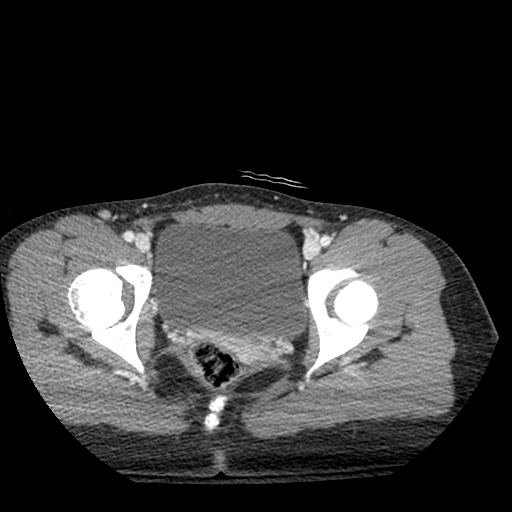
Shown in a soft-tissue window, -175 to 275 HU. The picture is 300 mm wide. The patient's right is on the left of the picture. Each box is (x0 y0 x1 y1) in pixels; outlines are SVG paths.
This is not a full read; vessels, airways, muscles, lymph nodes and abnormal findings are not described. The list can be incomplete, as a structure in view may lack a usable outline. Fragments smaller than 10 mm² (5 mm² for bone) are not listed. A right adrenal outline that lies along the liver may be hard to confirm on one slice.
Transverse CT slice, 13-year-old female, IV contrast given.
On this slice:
Right femoral head: outline M96 268L108 270L121 280V296L126 306L123 315L111 326L91 329L81 324L73 315L68 302V289L79 274Z; 9.7 cm²
Urinary bladder: outline M172 224L275 230L290 234L295 242L301 272L306 319L302 332L295 337L285 334L243 336L218 327H197L182 334L172 329L162 318L156 297L158 239Z; 51.4 cm²
Rectum: outline M201 339H212L219 342L241 361L242 370L239 377L223 391H212L199 383L191 375L182 360L181 350L189 343Z; 8.0 cm²
Uterus and cervix: outline M197 329H218L243 338L274 336L273 343L281 350L282 360L279 364L273 367L267 369H256L244 363L234 351L215 338L199 337L187 342L186 340Z; 6.1 cm²
Left femoral head: outline M353 281L365 282L374 290L377 297L376 308L373 316L367 321L359 324H353L345 321L335 310V301L339 293L347 284Z; 5.0 cm²
Other bones: outline M128 264L144 267L151 275L150 288L135 327V348L143 366V372H140L121 356L93 339L91 332L111 327L124 315L127 306L122 296L123 282L115 269L118 266Z; (206 414 217 428); (210 397 224 411); outline M326 268H350L358 274L338 293L334 301V310L342 320L349 324L366 323L370 326L357 345L324 362L307 375L319 353V335L310 307L307 305L308 282L311 275Z
Skin surface: outline M206 182L248 184L320 203L364 206L388 212L439 237L463 261L491 316L497 340L467 400L445 428L408 461L386 475L354 479L241 484L142 483L96 456L49 407L26 369L8 322L1 289V238L19 224L53 210L94 202L144 198Z